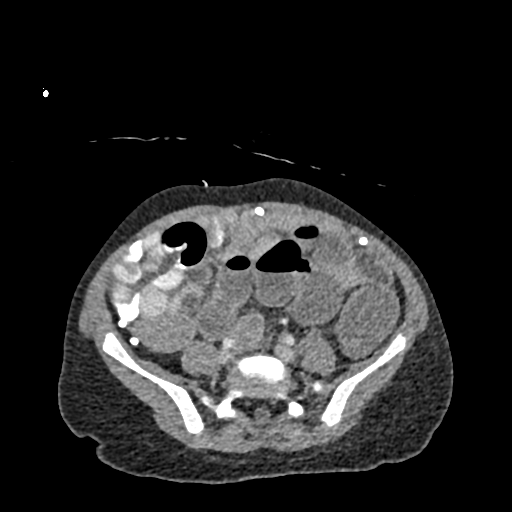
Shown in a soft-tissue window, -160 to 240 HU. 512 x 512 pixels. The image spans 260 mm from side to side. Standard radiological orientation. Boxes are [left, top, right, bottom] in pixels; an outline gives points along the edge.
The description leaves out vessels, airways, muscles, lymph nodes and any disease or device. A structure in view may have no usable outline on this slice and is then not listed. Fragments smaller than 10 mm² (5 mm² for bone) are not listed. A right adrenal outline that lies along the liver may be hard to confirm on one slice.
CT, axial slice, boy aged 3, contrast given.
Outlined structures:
Small intestine: outline 252,207 294,210 360,232 385,256 396,285 362,282 352,286 331,273 314,269 284,305 263,311 264,337 250,351 233,353 230,350 232,342 225,335 218,339 199,336 184,347 167,352 133,345 118,324 118,313 107,293 108,278 118,258 144,236 184,218 205,212; 68.5 cm². Large intestine: outline 314,270 329,274 350,287 371,283 395,292 401,306 399,320 387,339 366,359 350,360 340,351 334,335 339,312 329,322 308,326 297,324 286,312 286,305; 16.2 cm². The bones are at outline 108,333 114,335 130,358 143,370 158,378 179,386 186,391 203,425 199,432 192,433 188,430 177,404 160,385 128,367 103,349 103,343; [216, 391, 241, 417]; [238, 356, 283, 381]; [288, 402, 302, 416]; outline 398,335 401,335 405,339 405,344 403,348 368,373 354,385 345,401 339,420 332,425 328,425 322,419 322,416 338,386 345,380 363,371 374,363 384,354. Skin surface at outline 275,177 309,183 340,199 389,235 416,264 437,305 451,353 451,397 441,422 428,443 415,455 362,471 295,474 207,484 144,477 115,469 67,425 58,402 66,321 82,275 122,220 157,192 180,185 230,185.